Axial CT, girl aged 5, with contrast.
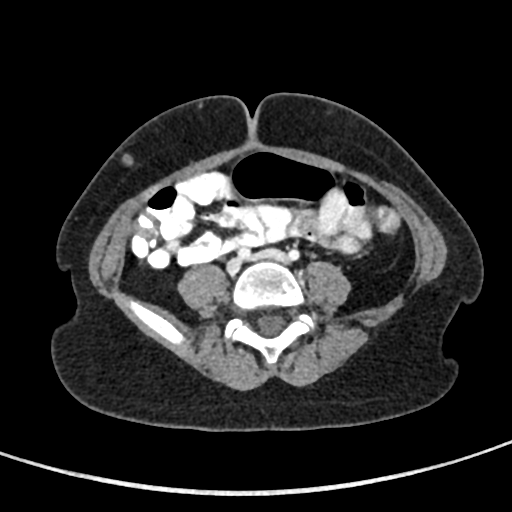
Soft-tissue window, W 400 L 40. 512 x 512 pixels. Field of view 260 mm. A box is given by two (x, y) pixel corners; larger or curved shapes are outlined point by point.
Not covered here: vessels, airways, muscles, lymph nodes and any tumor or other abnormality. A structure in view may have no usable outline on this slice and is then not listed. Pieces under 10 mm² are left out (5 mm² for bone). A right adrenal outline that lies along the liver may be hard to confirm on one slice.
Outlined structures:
Small intestine at outline (218, 171) (228, 177) (234, 192) (246, 202) (303, 210) (318, 209) (321, 201) (340, 184) (342, 178) (351, 178) (362, 185) (367, 198) (377, 204) (372, 214) (371, 239) (361, 249) (343, 254) (302, 237) (288, 236) (264, 245) (241, 246) (209, 261) (183, 267) (177, 262) (177, 255) (164, 246) (182, 230) (169, 215) (179, 195) (176, 183) with a hole (218, 199) (224, 201) (218, 213) (204, 211) (199, 217) (214, 221) (220, 227) (235, 228) (239, 233) (223, 239) (208, 229) (185, 246) (181, 238) (193, 229) (194, 204) (206, 206). The large intestine is at outline (168, 184) (172, 184) (177, 190) (177, 197) (168, 212) (168, 216) (181, 229) (174, 237) (169, 239) (161, 235) (157, 236) (157, 245) (170, 253) (170, 263) (166, 267) (156, 269) (132, 252) (130, 236) (134, 220) (142, 206) (152, 194); outline (262, 150) (325, 168) (331, 172) (336, 185) (316, 203) (280, 198) (258, 201) (244, 199) (232, 185) (231, 169) (244, 156); outline (382, 205) (390, 206) (398, 213) (400, 217) (400, 227) (398, 232) (395, 234) (381, 232) (376, 228) (374, 224) (374, 213). The bones are at outline (132, 302) (140, 305) (167, 321) (181, 334) (182, 339) (178, 343) (174, 343) (150, 327) (135, 313) (131, 307); outline (302, 314) (308, 316) (313, 325) (309, 325) (309, 329) (306, 332) (297, 335) (281, 350) (275, 361) (271, 363) (268, 362) (264, 354) (259, 349) (243, 341) (234, 339) (231, 336) (227, 337) (225, 334) (228, 323) (233, 319) (238, 319) (243, 325) (260, 337) (272, 339) (279, 336) (294, 322) (300, 321) (301, 320) (299, 317); outline (262, 262) (274, 263) (285, 268) (297, 283) (303, 300) (294, 305) (272, 303) (249, 308) (237, 304) (234, 300) (234, 290) (239, 278) (248, 268). Skin surface: outline (285, 92) (309, 94) (337, 102) (381, 127) (418, 163) (470, 228) (481, 254) (483, 277) (477, 295) (456, 314) (447, 330) (446, 348) (456, 371) (451, 387) (436, 402) (403, 419) (368, 427) (306, 431) (210, 433) (167, 429) (115, 419) (85, 406) (59, 379) (51, 354) (52, 338) (69, 316) (74, 303) (70, 282) (57, 259) (56, 247) (60, 230) (77, 199) (113, 151) (154, 116) (184, 102) (207, 96) (230, 96) (252, 104).